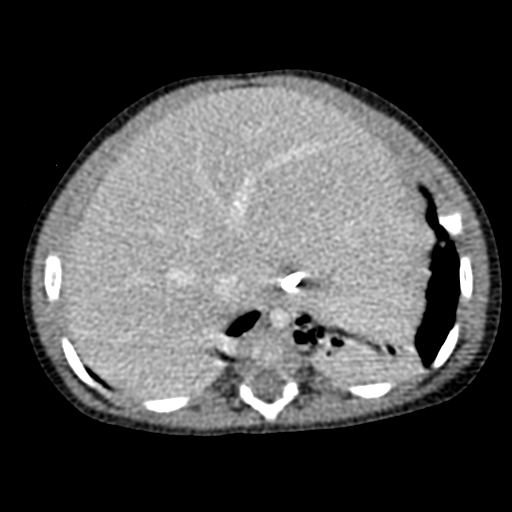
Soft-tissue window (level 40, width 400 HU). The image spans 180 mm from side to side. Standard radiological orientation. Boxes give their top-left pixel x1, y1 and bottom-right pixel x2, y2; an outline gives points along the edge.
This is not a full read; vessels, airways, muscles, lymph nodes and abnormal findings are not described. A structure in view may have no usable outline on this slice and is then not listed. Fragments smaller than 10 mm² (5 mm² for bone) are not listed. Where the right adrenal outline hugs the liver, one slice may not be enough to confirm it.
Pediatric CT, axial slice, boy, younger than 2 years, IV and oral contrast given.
Structures:
| Structure | Location |
|---|---|
| Liver | outline [249, 87, 282, 88, 316, 98, 358, 123, 382, 146, 419, 212, 427, 241, 423, 264, 396, 236, 381, 231, 369, 233, 355, 241, 343, 257, 325, 265, 302, 263, 280, 271, 258, 296, 230, 313, 219, 328, 213, 366, 197, 384, 165, 395, 149, 395, 119, 387, 103, 377, 86, 359, 66, 316, 66, 266, 80, 217, 112, 165, 148, 129, 194, 100]; about 82.1 cm² on this slice |
| Right lung | x1=229 y1=313 x2=256 y2=334 |
| Spinal canal | x1=253 y1=371 x2=282 y2=398 |
| Esophagus | x1=274 y1=266 x2=315 y2=296; about 1.2 cm² on this slice |
| Spleen | outline [374, 235, 390, 236, 402, 244, 413, 256, 422, 281, 422, 302, 417, 319, 405, 335, 394, 340, 354, 333, 337, 324, 316, 306, 318, 296, 336, 284, 351, 250]; about 9.8 cm² on this slice |
| Left lung | outline [448, 242, 453, 245, 457, 255, 459, 289, 453, 322, 434, 357, 426, 363, 420, 355, 416, 339, 428, 307, 427, 291, 433, 273, 432, 264, 436, 252]; x1=427 y1=206 x2=444 y2=237; about 4.0 cm² on this slice |
| Skeleton | x1=45 y1=256 x2=61 y2=299; outline [64, 338, 72, 346, 83, 369, 94, 385, 84, 381, 76, 373, 69, 363, 62, 345, 62, 340]; x1=145 y1=397 x2=187 y2=412; x1=240 y1=382 x2=297 y2=418; x1=350 y1=383 x2=390 y2=397; x1=434 y1=326 x2=457 y2=366; x1=440 y1=213 x2=461 y2=233; x1=460 y1=257 x2=472 y2=297 |
| Outer skin contour | outline [277, 69, 324, 72, 378, 94, 412, 116, 469, 183, 491, 225, 501, 270, 499, 324, 485, 362, 473, 380, 447, 401, 348, 427, 260, 434, 170, 435, 111, 425, 85, 415, 47, 377, 34, 353, 24, 318, 22, 268, 26, 246, 40, 211, 87, 142, 119, 112, 146, 94, 193, 76] |